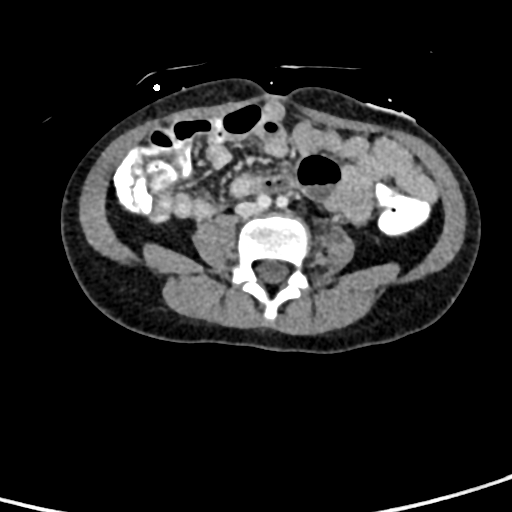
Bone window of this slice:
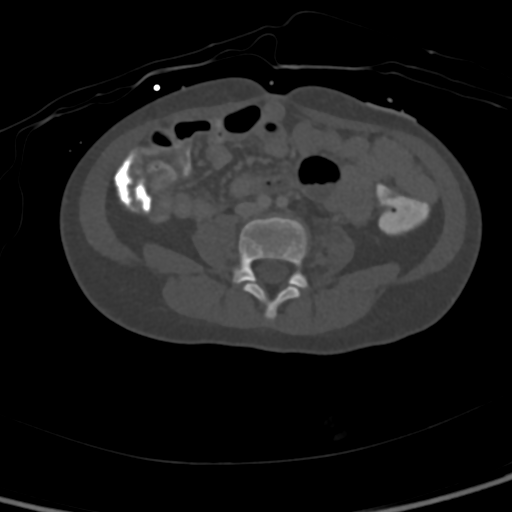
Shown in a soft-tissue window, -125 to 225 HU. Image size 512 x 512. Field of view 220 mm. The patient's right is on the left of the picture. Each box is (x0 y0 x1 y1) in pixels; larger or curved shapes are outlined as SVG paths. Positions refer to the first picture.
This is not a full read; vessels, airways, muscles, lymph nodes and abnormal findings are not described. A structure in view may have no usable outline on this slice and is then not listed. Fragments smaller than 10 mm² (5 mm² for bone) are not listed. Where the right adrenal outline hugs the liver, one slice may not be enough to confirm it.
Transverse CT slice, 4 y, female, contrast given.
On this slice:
[{"structure": "small intestine", "location": ["outline M264 100H276L286 107L281 122L288 134L297 121L308 120L313 126L333 130L343 139L354 135L370 142L379 136L394 139L436 182L439 188L437 202L431 204L388 181H374V213L368 222L356 227L345 214L330 211L296 188L233 198L228 190L238 175H288L296 167L299 150L292 145L286 156L273 157L265 153L263 142L251 134L244 140L224 142L233 156L216 169L205 153L208 136L196 134L190 149L192 173L188 178L177 181L170 193L183 191L191 198L226 203L228 206L224 210L198 223L193 217L179 218L168 211L140 215L122 206L114 188V173L124 157L150 131L171 121L213 116Z with a hole M322 149L340 157L358 158L355 164L343 166L320 155L318 152Z"]},
{"structure": "large intestine", "location": ["(149 214 170 223)", "outline M377 183H389L402 193L426 203L429 206V215L425 222L419 227L399 235H387L383 233L378 227V207L374 191Z"]},
{"structure": "bones", "location": ["outline M276 217L295 220L303 227L306 237L305 253L299 265L275 257L254 259L250 267L256 279L255 282L269 301L289 285L288 280L297 271L305 278L307 285L298 289L300 293L298 297L281 302L276 308L275 316L271 319L265 316L266 304L243 289L245 281L236 283L233 277L234 270L240 266L238 248L244 226L251 221L260 222Z"]},
{"structure": "skin surface", "location": ["outline M226 78L251 82L271 94H287L306 86L336 90L379 108L409 116L451 153L475 194L481 233L469 276L455 300L438 319L414 333L386 343L339 353H296L157 339L117 323L88 298L66 256L60 227L62 200L78 163L113 126L153 100L187 86Z"]}]